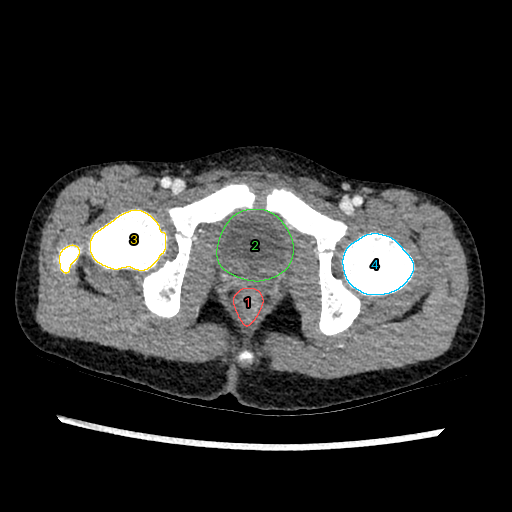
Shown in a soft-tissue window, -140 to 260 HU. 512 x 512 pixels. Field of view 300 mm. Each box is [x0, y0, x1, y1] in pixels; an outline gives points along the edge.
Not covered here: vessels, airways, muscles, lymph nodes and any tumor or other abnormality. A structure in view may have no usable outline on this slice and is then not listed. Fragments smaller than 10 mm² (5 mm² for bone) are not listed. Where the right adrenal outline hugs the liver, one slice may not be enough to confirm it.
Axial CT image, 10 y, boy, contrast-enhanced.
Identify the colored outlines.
1: rectum
2: urinary bladder
3: right proximal femur
4: left proximal femur
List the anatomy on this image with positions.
- Right proximal femur: [59, 244, 79, 273]; outline 135,209 150,215 157,222 160,230 165,233 163,253 144,270 129,266 113,269 97,262 90,252 90,240 93,234 119,215; about 13.3 cm² on this slice
- Urinary bladder: outline 246,209 264,209 273,213 285,225 292,239 293,254 288,267 269,279 254,281 237,277 224,270 217,260 217,244 224,226 233,215; about 15.3 cm² on this slice
- Rectum: [233, 288, 263, 326]; about 3.0 cm² on this slice
- Left proximal femur: outline 371,233 386,235 394,239 413,262 413,271 407,281 389,293 363,293 353,287 344,274 342,259 346,248 362,236; about 11.7 cm² on this slice
- Other bones: outline 231,184 247,186 255,196 251,208 237,207 220,220 200,222 194,228 189,259 180,289 180,308 175,315 168,318 155,314 145,303 143,282 167,261 173,261 178,253 175,236 181,233 176,229 169,210 199,201; [240, 352, 251, 358]; outline 275,189 291,192 312,209 347,227 345,233 335,243 330,268 331,274 360,301 360,310 351,324 336,334 327,335 319,328 321,288 316,239 311,234 295,228 278,212 266,209 266,198
- Outer skin contour: outline 245,146 288,150 350,178 406,186 435,196 452,207 473,238 483,280 483,322 471,349 432,377 390,393 322,409 268,411 246,407 227,397 196,400 162,393 82,368 40,350 29,340 16,313 18,267 34,210 59,179 93,164 125,160 178,162